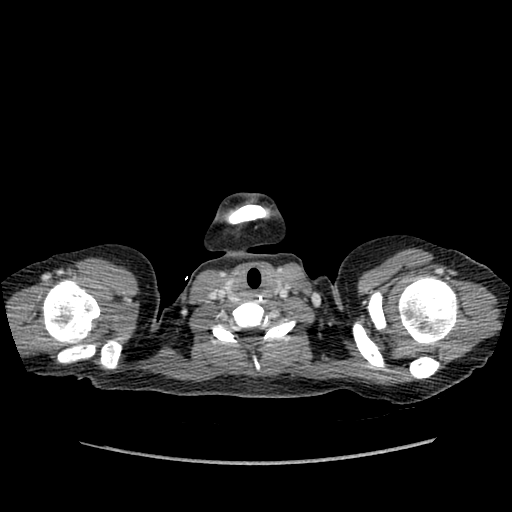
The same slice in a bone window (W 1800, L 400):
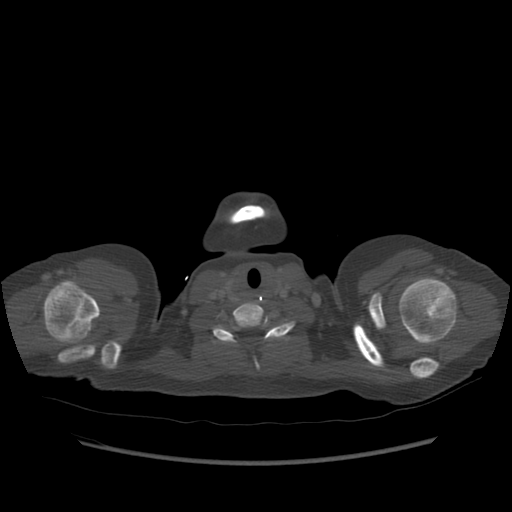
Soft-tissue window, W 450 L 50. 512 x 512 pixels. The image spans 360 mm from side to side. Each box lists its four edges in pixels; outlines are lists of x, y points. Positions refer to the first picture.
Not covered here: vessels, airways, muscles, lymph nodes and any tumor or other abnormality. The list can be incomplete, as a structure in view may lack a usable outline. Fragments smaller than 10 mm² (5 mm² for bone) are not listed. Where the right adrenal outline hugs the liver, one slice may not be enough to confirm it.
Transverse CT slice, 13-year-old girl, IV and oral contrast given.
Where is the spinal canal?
At left=238, top=328, right=259, bottom=343.
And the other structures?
Esophagus: left=249, top=292, right=270, bottom=303
Bones: outline (66, 280) (74, 282) (80, 289) (89, 294) (100, 309) (99, 315) (91, 321) (92, 326) (88, 334) (73, 342) (63, 342) (56, 339) (49, 333) (44, 322) (43, 306) (46, 297) (50, 290); left=58, top=344, right=95, bottom=362; left=101, top=341, right=120, bottom=367; left=213, top=325, right=235, bottom=342; left=229, top=204, right=267, bottom=223; left=232, top=302, right=263, bottom=327; outline (291, 321) (294, 322) (294, 325) (284, 336) (273, 336) (266, 338) (264, 337) (266, 332) (270, 328); outline (357, 323) (364, 329) (368, 338) (378, 349) (382, 358) (382, 364) (380, 366) (376, 366) (369, 362) (359, 350) (353, 333) (353, 328); left=368, top=292, right=385, bottom=329; outline (426, 277) (444, 282) (454, 293) (456, 306) (456, 321) (452, 328) (443, 337) (427, 344) (418, 342) (408, 332) (402, 324) (399, 308) (400, 297) (404, 290) (420, 278); left=410, top=357, right=438, bottom=378
Skin surface: outline (238, 193) (262, 194) (272, 200) (284, 223) (278, 247) (296, 257) (313, 276) (332, 276) (358, 246) (376, 238) (396, 235) (412, 236) (455, 250) (487, 267) (505, 283) (509, 297) (497, 338) (486, 361) (448, 389) (427, 399) (405, 404) (364, 397) (345, 389) (303, 397) (177, 395) (105, 389) (84, 379) (42, 375) (28, 368) (14, 339) (1, 294) (1, 286) (8, 277) (57, 254) (116, 244) (132, 248) (147, 259) (155, 274) (161, 299) (170, 302) (209, 256) (206, 233) (221, 203)